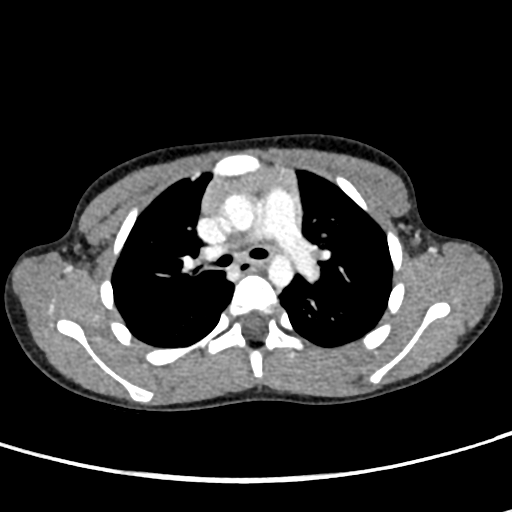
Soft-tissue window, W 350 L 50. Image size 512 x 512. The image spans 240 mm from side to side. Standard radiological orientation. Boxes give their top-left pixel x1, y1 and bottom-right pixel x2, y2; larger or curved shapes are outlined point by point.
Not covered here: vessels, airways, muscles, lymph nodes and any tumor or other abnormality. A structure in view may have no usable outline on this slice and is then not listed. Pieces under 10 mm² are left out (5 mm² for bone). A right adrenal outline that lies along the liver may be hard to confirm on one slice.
Axial CT, girl aged 3, with contrast.
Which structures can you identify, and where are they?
Right lung: outline [204, 174, 209, 175, 209, 179, 199, 201, 195, 224, 188, 228, 194, 232, 198, 245, 195, 253, 187, 253, 180, 258, 179, 273, 195, 277, 207, 271, 221, 272, 233, 286, 231, 298, 214, 327, 200, 339, 183, 346, 153, 345, 130, 330, 118, 309, 112, 286, 114, 269, 130, 232, 152, 202, 177, 182, 194, 182]. The heart is at outline [277, 187, 283, 188, 293, 200, 296, 226, 303, 244, 300, 262, 296, 264, 272, 241, 245, 240, 229, 243, 225, 252, 214, 260, 209, 259, 206, 251, 210, 244, 202, 239, 198, 232, 199, 221, 202, 218, 215, 218, 224, 200, 231, 194, 257, 200]. The thymus is at outline [262, 164, 293, 170, 296, 177, 301, 210, 299, 229, 294, 199, 282, 186, 273, 187, 257, 199, 253, 199, 243, 193, 230, 193, 222, 200, 219, 210, 214, 217, 202, 215, 200, 210, 202, 200, 209, 183, 214, 178, 250, 174, 256, 172]. The esophagus is at x1=239 y1=259 x2=270 y2=272. Left lung at outline [303, 170, 332, 182, 379, 225, 385, 234, 391, 259, 391, 290, 381, 318, 360, 338, 334, 347, 323, 347, 302, 337, 292, 326, 279, 300, 282, 290, 297, 274, 314, 282, 320, 275, 319, 263, 330, 256, 327, 249, 310, 242, 302, 232, 303, 212, 297, 175]. The bones are at outline [60, 320, 68, 320, 77, 324, 81, 328, 86, 341, 93, 353, 116, 375, 132, 385, 150, 392, 152, 394, 150, 399, 147, 401, 134, 399, 124, 385, 106, 372, 95, 361, 81, 343, 75, 338, 62, 333, 57, 328, 57, 324]; x1=100 y1=281 x2=112 y2=308; x1=111 y1=322 x2=130 y2=345; x1=114 y1=210 x2=136 y2=253; outline [222, 314, 224, 314, 228, 319, 227, 326, 211, 339, 215, 340, 219, 338, 228, 332, 234, 324, 237, 323, 240, 326, 240, 332, 245, 342, 242, 346, 235, 344, 221, 349, 215, 353, 211, 353, 208, 349, 208, 341, 203, 346, 198, 345, 193, 347, 173, 361, 167, 363, 157, 365, 147, 359, 147, 355, 155, 350, 186, 349, 197, 344, 216, 327, 220, 321]; outline [235, 155, 251, 156, 256, 159, 258, 166, 253, 170, 230, 175, 220, 174, 215, 171, 217, 164, 221, 160]; outline [249, 275, 262, 278, 273, 290, 276, 301, 274, 303, 271, 303, 267, 307, 268, 311, 252, 308, 243, 313, 233, 314, 230, 310, 230, 307, 236, 287, 244, 278]; x1=251 y1=351 x2=262 y2=376; outline [272, 320, 274, 321, 275, 325, 280, 331, 287, 336, 297, 339, 301, 347, 273, 347, 270, 349, 266, 345, 265, 341, 269, 333, 269, 323]; x1=282 y1=314 x2=289 y2=327; outline [339, 177, 349, 182, 355, 188, 364, 201, 366, 205, 365, 208, 358, 204, 341, 188, 337, 182, 337, 179]; x1=364 y1=325 x2=389 y2=348; outline [440, 302, 444, 302, 449, 306, 450, 309, 448, 313, 442, 317, 432, 320, 423, 329, 409, 350, 377, 382, 373, 382, 370, 379, 372, 375, 393, 360, 404, 349, 421, 326, 430, 307]; x1=388 y1=233 x2=402 y2=269; x1=388 y1=284 x2=404 y2=312. Skin surface at outline [299, 133, 350, 138, 385, 153, 407, 174, 419, 211, 429, 226, 442, 234, 476, 244, 493, 259, 501, 278, 498, 307, 483, 332, 457, 359, 413, 385, 355, 403, 309, 405, 254, 401, 153, 414, 121, 411, 92, 403, 57, 384, 31, 361, 2, 308, 2, 285, 25, 252, 56, 238, 65, 230, 83, 194, 96, 179, 131, 158, 159, 148].